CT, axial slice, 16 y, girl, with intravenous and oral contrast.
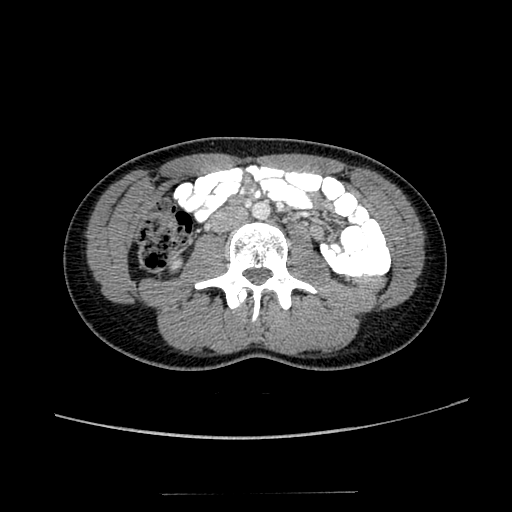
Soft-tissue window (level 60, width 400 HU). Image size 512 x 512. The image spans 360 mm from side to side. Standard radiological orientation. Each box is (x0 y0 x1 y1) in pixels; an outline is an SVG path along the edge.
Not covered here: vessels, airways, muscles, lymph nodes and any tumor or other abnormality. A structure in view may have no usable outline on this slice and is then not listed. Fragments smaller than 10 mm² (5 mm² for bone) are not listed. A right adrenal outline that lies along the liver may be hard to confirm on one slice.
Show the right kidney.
At (169 257 183 271).
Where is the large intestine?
Outline M167 194H171L186 213L193 214L203 229L189 245L174 255L161 271L152 273L143 268L139 262V244L134 241L133 233L149 208Z; (352 275 386 291).
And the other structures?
- Small intestine: outline M247 165L324 175L338 180L381 229L389 252L387 270L347 275L332 269L310 232L311 227L318 223L332 236L340 235L347 221L331 209L315 206L308 211H299L269 197H236L201 222L193 211L184 209L173 194L180 184L193 183L199 175Z
- Bones: outline M247 223L269 224L283 234L288 244L285 264L288 273L312 286L316 291L314 293L294 288L290 293L291 304L284 309L277 294L264 288L260 293L258 314L254 318L253 291L250 288L246 289L245 299L237 307L231 308L222 288L216 285L200 289L195 287L198 282L220 276L228 270L229 244L233 232Z with a hole M262 265L269 268L273 275L261 285H254L242 275L246 268Z
- Skin surface: outline M214 136L291 138L339 146L368 156L405 179L434 213L443 234L447 258L439 302L420 333L404 347L381 359L333 370L305 369L253 357L213 369L182 371L144 363L100 339L78 313L64 276V243L76 209L89 191L121 164L158 148Z